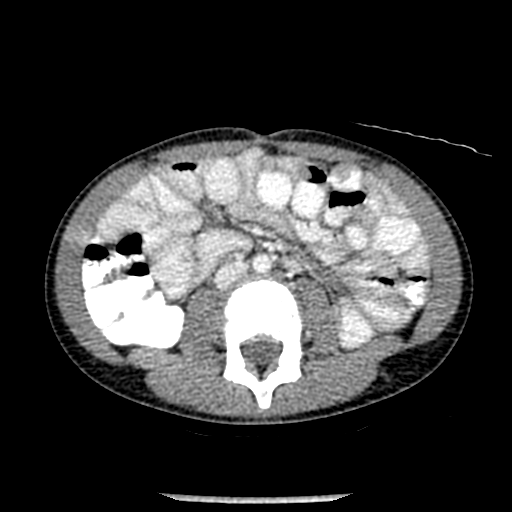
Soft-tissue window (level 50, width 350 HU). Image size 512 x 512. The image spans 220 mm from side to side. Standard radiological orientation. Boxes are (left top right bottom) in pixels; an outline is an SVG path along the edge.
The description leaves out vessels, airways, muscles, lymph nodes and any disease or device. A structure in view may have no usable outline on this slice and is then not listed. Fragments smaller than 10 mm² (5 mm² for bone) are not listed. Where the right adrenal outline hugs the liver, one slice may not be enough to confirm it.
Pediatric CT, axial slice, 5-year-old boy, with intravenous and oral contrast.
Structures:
Small intestine: outline M252 146L267 153L307 158L325 165L349 160L380 178L402 200L421 231L430 257L429 267L410 266L397 275V294L414 312L406 325L391 331L380 330L361 345L342 349L338 336L340 302L350 297L344 284L282 233L259 223H234L216 203L205 212L203 223L213 228L243 232L252 238L253 248L245 256L235 255L221 261L177 302L167 298L156 280L144 249V234L138 228L113 240L98 234L96 219L99 213L156 167L169 162L217 158Z
Large intestine: outline M133 231L143 237V257L164 301L182 309L181 332L173 346L116 345L104 335L86 306L82 287V259L86 243L95 238L112 243Z; outline M410 270H426L430 275L431 284L429 296L425 305L420 308H415L407 304L398 289L400 276L404 272Z
Skeleton: outline M261 280L275 281L287 288L296 303L301 324L300 376L294 381L278 384L271 392L267 408L259 406L250 388L224 377L228 350L225 329L230 321L224 313L228 300L243 284Z with a hole M257 332L271 334L283 342L279 366L261 382L244 368L238 348L239 342Z
Outer skin contour: outline M222 126L257 131L312 129L348 138L398 159L437 194L465 241L473 287L462 332L446 358L430 374L391 397L331 417L284 425L233 426L187 419L128 400L99 385L70 359L51 326L44 291L48 252L65 211L96 175L124 156L179 134Z